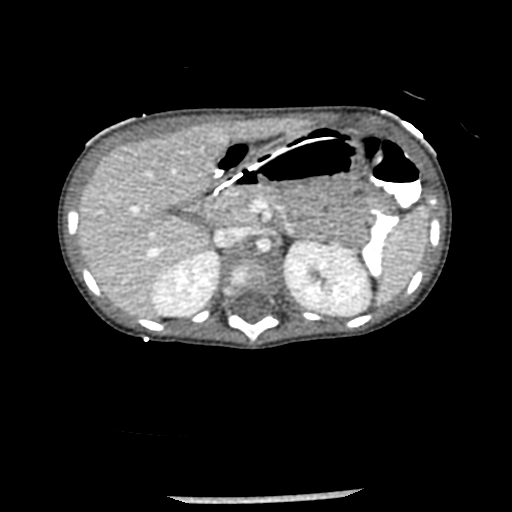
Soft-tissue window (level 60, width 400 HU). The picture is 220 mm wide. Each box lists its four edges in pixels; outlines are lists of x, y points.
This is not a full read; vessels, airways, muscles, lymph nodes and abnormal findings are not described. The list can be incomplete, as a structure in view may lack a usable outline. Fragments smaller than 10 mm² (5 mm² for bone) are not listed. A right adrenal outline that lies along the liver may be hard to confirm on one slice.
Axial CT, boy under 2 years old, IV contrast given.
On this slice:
Liver: outline (260, 118) (299, 118) (317, 123) (256, 138) (229, 139) (208, 164) (207, 184) (197, 193) (164, 210) (206, 230) (211, 235) (210, 246) (162, 266) (153, 275) (147, 296) (159, 320) (134, 315) (115, 305) (98, 285) (78, 243) (81, 195) (100, 158) (114, 146) (130, 140) (162, 136) (209, 122)
Right kidney: outline (206, 250) (214, 252) (220, 261) (217, 284) (208, 302) (190, 315) (182, 317) (160, 315) (154, 308) (149, 295) (157, 273) (165, 266)
Duodenum: left=196, top=175, right=235, bottom=229
Large intestine: outline (234, 139) (242, 139) (250, 142) (253, 145) (252, 153) (235, 168) (209, 181) (208, 173) (211, 162) (226, 144); outline (360, 132) (383, 137) (402, 146) (419, 166) (423, 178) (421, 200) (398, 220) (385, 241) (383, 269) (378, 283) (373, 279) (361, 256) (372, 222) (370, 207) (380, 206) (394, 213) (399, 209) (388, 194) (366, 179) (362, 165)
Stomach: outline (320, 125) (346, 130) (357, 138) (360, 166) (354, 176) (263, 184) (240, 189) (230, 182) (229, 175) (246, 162) (288, 138)
Pancreas: outline (260, 186) (271, 186) (279, 190) (279, 193) (276, 197) (258, 196) (249, 202) (247, 208) (254, 218) (254, 221) (252, 223) (240, 224) (234, 222) (231, 216) (231, 204) (235, 196) (249, 188); outline (305, 215) (340, 224) (362, 225) (365, 227) (367, 234) (358, 250) (326, 240) (301, 236) (298, 235) (294, 229) (296, 222)
Spinal canal: left=233, top=289, right=271, bottom=321
Small intestine: outline (358, 177) (391, 198) (397, 210) (380, 204) (370, 204) (369, 226) (361, 222) (344, 222) (307, 213) (290, 221) (285, 209) (278, 201) (284, 185)
Left kidney: outline (301, 240) (346, 249) (357, 256) (367, 272) (371, 288) (371, 300) (365, 310) (351, 316) (334, 316) (310, 310) (295, 300) (284, 279) (283, 263) (292, 244)
Spleen: outline (421, 204) (427, 207) (429, 213) (428, 235) (423, 255) (402, 290) (389, 301) (377, 306) (378, 294) (385, 270) (387, 243) (398, 224)
Skeleton: left=68, top=211, right=78, bottom=233; left=83, top=270, right=99, bottom=294; left=139, top=319, right=162, bottom=330; left=193, top=311, right=208, bottom=322; outline (233, 315) (236, 315) (248, 324) (255, 324) (267, 316) (270, 316) (275, 319) (277, 323) (274, 326) (267, 327) (261, 331) (254, 339) (252, 339) (239, 328) (230, 325) (229, 318); left=306, top=314, right=317, bottom=318; left=347, top=315, right=370, bottom=327; left=408, top=271, right=421, bottom=293; left=430, top=220, right=439, bottom=245
Outer skin contour: outline (340, 104) (377, 108) (410, 124) (431, 147) (445, 179) (451, 204) (449, 247) (435, 284) (414, 309) (388, 325) (361, 335) (261, 349) (236, 349) (135, 337) (107, 323) (86, 302) (62, 256) (58, 239) (58, 204) (72, 165) (99, 132) (129, 118) (182, 108) (258, 109)